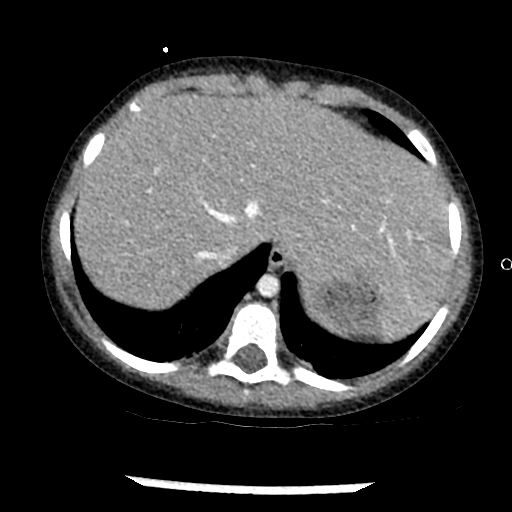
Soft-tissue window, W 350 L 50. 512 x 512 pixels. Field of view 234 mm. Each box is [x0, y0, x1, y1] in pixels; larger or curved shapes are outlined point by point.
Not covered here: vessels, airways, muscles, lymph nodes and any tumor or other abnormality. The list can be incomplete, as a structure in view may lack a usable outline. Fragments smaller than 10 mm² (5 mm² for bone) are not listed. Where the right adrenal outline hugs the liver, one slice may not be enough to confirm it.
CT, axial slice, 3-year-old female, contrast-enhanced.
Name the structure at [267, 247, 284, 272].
Esophagus.
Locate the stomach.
Outline 358,275 367,276 378,289 377,315 382,336 381,343 341,337 322,326 307,312 305,299 310,291 334,280.
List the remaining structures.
- Right lung: outline 264,245 268,249 263,271 234,305 221,332 200,349 194,348 179,357 160,361 141,357 116,342 92,316 77,279 78,265 89,285 113,304 144,314 177,316 213,278 255,254
- Left lung: outline 287,273 293,277 295,296 301,313 308,322 328,336 356,346 390,347 412,338 410,345 378,369 350,377 326,376 311,361 300,355 296,347 290,348 284,338 280,311 282,279; outline 371,113 375,113 391,123 406,138 412,149 410,150 405,145 399,143 385,131 383,131 370,118
- Liver: outline 178,93 228,98 275,94 316,103 367,133 400,146 432,169 447,202 452,268 444,291 426,320 411,333 387,340 380,314 382,293 372,277 366,273 350,274 310,287 301,280 284,250 271,241 259,243 232,263 213,272 178,302 164,309 128,305 96,287 80,261 74,234 76,204 84,178 123,122 151,102
- Skeleton: [59, 212, 69, 258]; [84, 134, 104, 164]; outline 105,341 124,352 143,360 157,363 172,364 176,368 171,371 160,373 150,373 141,371 128,365 115,356 106,347 104,343; outline 251,304 265,307 273,314 275,320 276,365 287,375 289,379 286,383 274,379 249,382 242,381 232,375 210,373 210,368 222,361 237,366 247,374 256,372 268,364 265,352 251,341 240,347 228,358 226,357 235,319 241,309; outline 298,368 303,368 326,379 342,384 347,388 339,391 334,391 322,389 307,384 296,377 294,371; outline 441,308 445,308 447,311 437,331 427,344 416,355 411,359 405,361 404,360 409,354 414,344 423,334 434,316; [408, 130, 435, 163]; [448, 203, 461, 253]
- Outer skin contour: outline 206,56 270,58 369,79 417,108 452,154 477,212 483,248 481,282 469,317 451,347 428,373 399,394 362,411 331,418 262,420 207,413 159,399 120,382 88,360 61,327 44,283 41,229 46,203 64,158 87,124 134,80 165,64